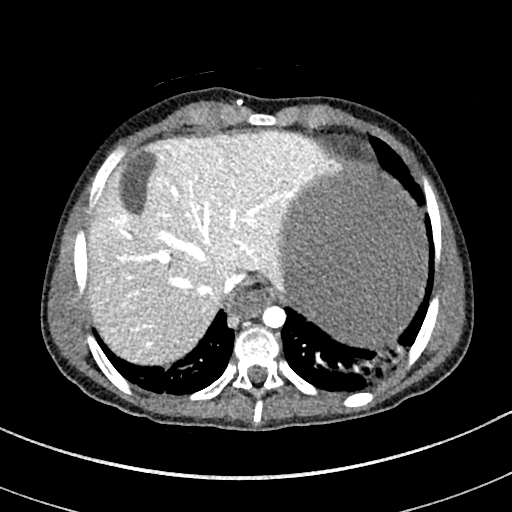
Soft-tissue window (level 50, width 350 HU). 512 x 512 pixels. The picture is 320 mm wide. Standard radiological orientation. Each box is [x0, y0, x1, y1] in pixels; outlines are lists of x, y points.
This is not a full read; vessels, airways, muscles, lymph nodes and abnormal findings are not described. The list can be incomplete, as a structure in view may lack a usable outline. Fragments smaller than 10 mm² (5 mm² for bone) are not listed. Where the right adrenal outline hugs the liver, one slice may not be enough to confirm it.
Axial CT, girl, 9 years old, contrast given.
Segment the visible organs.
- Spinal canal: [248, 365, 266, 382]
- Right lung: outline 219,313 224,315 225,325 233,332 231,352 221,374 208,385 197,390 173,393 168,392 165,387 161,392 142,387 136,381 133,382 123,375 114,366 104,349 132,366 159,368 164,373 172,371 178,373 181,379 185,370 189,369 190,374 199,371 193,369 194,365 204,359 199,357 188,362 186,357 198,347; 13.7 cm²
- Left lung: outline 290,312 298,314 302,318 303,324 312,324 330,340 347,347 353,352 349,358 351,362 348,365 340,359 337,359 335,364 331,365 321,355 320,349 314,349 312,352 307,352 304,349 299,358 309,359 315,370 322,368 329,374 336,374 338,380 340,375 359,376 363,381 361,387 351,390 345,387 324,389 307,381 290,366 284,352 285,340 282,336 282,329; outline 372,139 377,139 382,142 391,149 403,163 411,181 417,187 420,193 419,200 395,175 382,165 378,158 378,154 371,143; outline 421,306 425,308 425,314 414,338 410,340 410,336 407,336 406,332 412,321 416,317 418,310; 16.5 cm²
- Esophagus: [227, 272, 272, 318]; 6.0 cm²
- Liver: outline 256,131 299,133 343,166 339,171 308,180 285,209 279,233 283,291 261,271 233,273 223,283 223,298 210,323 183,356 156,365 133,363 120,357 96,328 89,303 89,232 109,177 120,167 119,199 130,218 140,218 148,206 149,178 158,165 158,154 146,147 148,144 169,138; 137.7 cm²
- Gallbladder: [120, 149, 157, 216]; 6.6 cm²
- Stomach: outline 351,161 383,172 411,196 421,216 426,237 427,275 422,299 400,335 380,347 361,347 334,338 296,311 286,292 282,251 286,213 306,184 342,172; 82.8 cm²
- Bones: [74, 233, 87, 290]; outline 89,337 91,337 96,342 112,366 123,378 127,384 129,393 126,393 117,387 102,371 95,360 88,343 87,340; outline 114,153 116,155 118,153 122,153 122,155 106,178 100,194 96,199 98,191 96,190 93,194 91,193 94,180 104,163; outline 229,365 235,366 235,371 232,377 216,395 205,399 191,398 193,394 206,388 216,381 224,373; outline 255,328 265,330 270,333 275,340 278,351 272,359 277,366 275,370 276,375 282,382 280,385 271,387 260,395 249,394 247,389 236,387 233,384 240,373 238,369 240,360 235,352 236,342 244,332 with a hole 255,363 265,366 268,369 268,377 264,387 259,391 249,382 246,374 247,368; [250, 114, 275, 124]; [254, 402, 261, 421]; outline 281,362 285,362 300,378 310,384 315,390 315,393 305,393 300,390 280,369; [344, 393, 372, 407]; outline 435,299 437,299 437,313 429,339 420,354 413,362 410,363 410,350 422,327 430,304; outline 425,181 434,196 439,213 440,247 438,258 434,242 432,221 427,208 428,206 425,190
- Skin surface: outline 209,87 229,88 266,98 329,96 349,100 389,116 419,142 439,174 459,222 473,280 473,327 469,345 458,365 435,387 365,419 247,434 161,425 127,415 87,395 59,369 42,336 40,304 56,228 76,181 98,147 128,118 175,94